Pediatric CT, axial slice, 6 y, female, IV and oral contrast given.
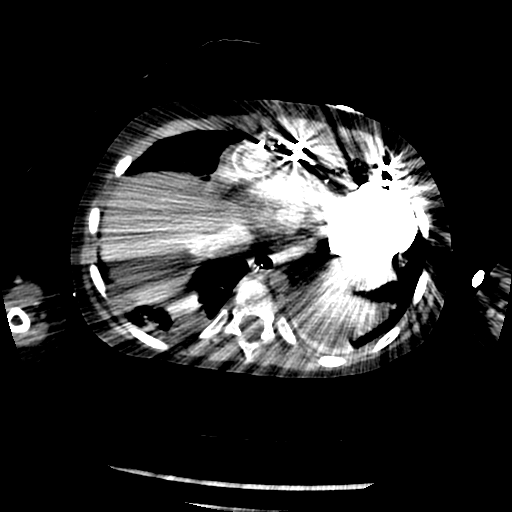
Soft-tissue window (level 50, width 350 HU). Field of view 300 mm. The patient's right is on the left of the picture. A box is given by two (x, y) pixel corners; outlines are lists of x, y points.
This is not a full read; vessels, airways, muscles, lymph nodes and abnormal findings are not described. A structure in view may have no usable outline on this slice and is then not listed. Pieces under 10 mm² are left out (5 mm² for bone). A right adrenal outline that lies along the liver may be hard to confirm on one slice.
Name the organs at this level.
Spinal canal, right lung, left lung, heart, esophagus and liver.
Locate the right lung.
Outline (196, 129) (236, 130) (242, 137) (223, 151) (217, 166) (205, 178) (176, 171) (129, 173) (128, 169) (131, 164) (154, 142); outline (143, 306) (152, 306) (162, 309) (170, 320) (169, 326) (166, 329) (162, 329) (152, 321) (146, 319) (143, 321) (137, 321) (133, 319) (133, 314) (140, 307); outline (225, 258) (243, 259) (247, 264) (247, 271) (233, 289) (229, 299) (214, 316) (209, 317) (202, 307) (198, 291) (190, 281) (192, 274) (202, 263) (209, 260).
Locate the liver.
Outline (145, 171) (175, 172) (204, 178) (245, 199) (257, 220) (193, 236) (188, 247) (198, 258) (191, 273) (175, 294) (153, 304) (132, 299) (117, 285) (104, 263) (99, 243) (104, 208) (111, 189) (124, 178).
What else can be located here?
- Spinal canal: outline (247, 315) (255, 315) (260, 318) (263, 327) (261, 332) (257, 335) (248, 335) (244, 333) (240, 328) (240, 321)
- Left lung: outline (417, 237) (426, 243) (428, 256) (415, 285) (409, 305) (391, 328) (370, 337) (370, 333) (387, 317) (389, 312) (388, 305) (375, 300) (373, 296) (380, 287) (396, 278) (398, 269) (403, 264) (406, 254)
- Heart: outline (280, 178) (309, 180) (354, 195) (372, 219) (385, 248) (385, 278) (361, 288) (336, 285) (305, 267) (284, 247) (264, 226) (258, 208) (247, 197) (257, 183)
- Esophagus: outline (259, 253) (264, 253) (272, 257) (274, 261) (274, 270) (272, 273) (267, 274) (253, 271) (251, 262) (253, 257)
- Skeleton: outline (14, 307) (18, 307) (29, 319) (29, 327) (24, 332) (15, 332) (11, 329) (11, 324) (9, 321) (9, 311) (11, 308); (88, 208)-(99, 233); (90, 265)-(105, 295); (115, 156)-(131, 175); outline (129, 326) (141, 330) (149, 336) (159, 340) (166, 347) (164, 349) (161, 349) (146, 344) (129, 331); (200, 310)-(226, 338); outline (245, 278) (256, 280) (273, 296) (271, 301) (273, 315) (271, 327) (274, 335) (266, 341) (264, 341) (261, 337) (264, 330) (263, 320) (258, 315) (253, 313) (244, 314) (241, 317) (238, 324) (241, 335) (239, 336) (225, 331) (226, 327) (234, 318) (233, 311) (237, 305) (236, 297) (238, 295) (241, 282); (239, 338)-(258, 361); (278, 318)-(295, 343); (321, 357)-(340, 365); (372, 327)-(399, 351); (414, 272)-(428, 302); (417, 210)-(429, 237)
- Outer skin contour: outline (22, 270) (46, 278) (67, 302) (65, 327) (61, 339) (57, 346) (39, 361) (29, 361) (22, 356) (14, 340) (6, 308) (1, 301) (3, 298) (1, 280); outline (194, 98) (285, 100) (308, 105) (345, 106) (396, 132) (421, 157) (443, 201) (449, 226) (449, 247) (445, 255) (447, 283) (443, 305) (429, 334) (416, 347) (380, 367) (354, 375) (274, 377) (136, 357) (115, 349) (90, 328) (72, 301) (73, 276) (70, 270) (70, 240) (84, 189) (108, 147) (137, 116) (162, 104); (470, 264)-(510, 344)